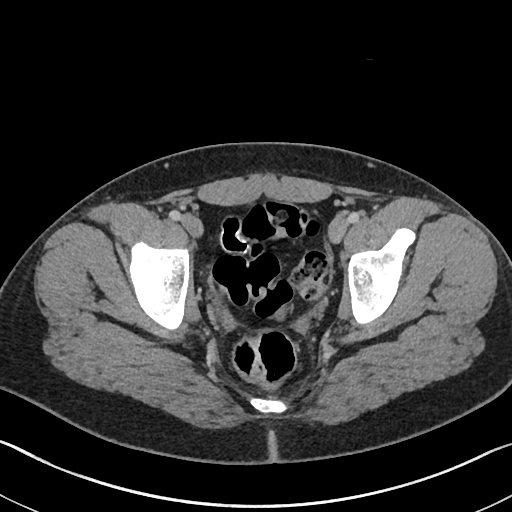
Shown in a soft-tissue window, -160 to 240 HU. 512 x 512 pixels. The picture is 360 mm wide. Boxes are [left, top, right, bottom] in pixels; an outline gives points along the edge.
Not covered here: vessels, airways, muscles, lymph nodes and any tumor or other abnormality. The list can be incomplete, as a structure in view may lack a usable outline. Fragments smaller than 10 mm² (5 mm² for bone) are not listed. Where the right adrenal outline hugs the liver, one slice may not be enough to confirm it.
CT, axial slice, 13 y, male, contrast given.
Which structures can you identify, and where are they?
- Large intestine: outline 306,250 322,250 326,253 329,261 324,278 326,290 319,299 311,302 295,293 289,315 280,321 259,319 250,308 227,302 211,275 212,262 220,254 253,259 270,251 282,264 281,275 287,278; outline 267,200 286,201 300,206 321,222 319,233 314,238 303,236 297,241 289,237 275,241 248,241 241,234 242,219 252,205 257,202 262,204
- Small intestine: outline 226,215 239,215 241,217 239,233 242,238 250,243 264,243 266,245 265,249 253,258 249,258 242,254 225,252 219,244 219,237 221,233 220,222
- Rectum: outline 260,327 273,327 286,333 292,340 297,354 295,371 287,382 274,392 265,392 245,383 232,368 232,344 239,341 246,330
- Skeleton: outline 140,242 152,248 187,252 189,267 183,316 178,326 172,329 161,325 149,316 136,296 130,275 130,264 132,248; [252, 400, 284, 411]; outline 401,228 412,231 414,238 405,250 395,294 380,315 370,321 360,323 352,311 348,281 350,260 355,254 381,249
- Outer skin contour: outline 233,142 295,142 363,154 422,178 482,223 511,258 510,388 458,419 392,445 329,459 254,466 193,463 126,449 91,435 20,397 1,391 0,285 27,248 72,206 118,176 177,152